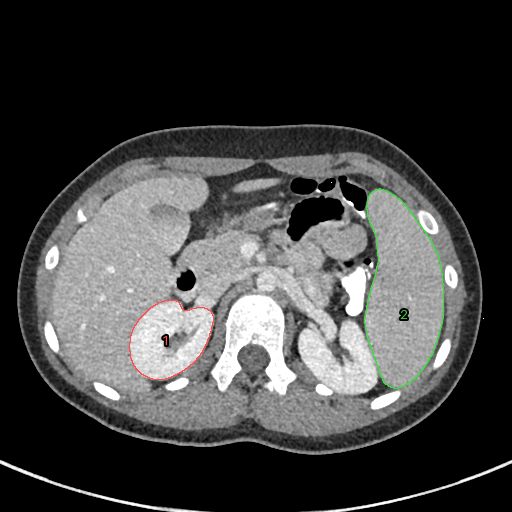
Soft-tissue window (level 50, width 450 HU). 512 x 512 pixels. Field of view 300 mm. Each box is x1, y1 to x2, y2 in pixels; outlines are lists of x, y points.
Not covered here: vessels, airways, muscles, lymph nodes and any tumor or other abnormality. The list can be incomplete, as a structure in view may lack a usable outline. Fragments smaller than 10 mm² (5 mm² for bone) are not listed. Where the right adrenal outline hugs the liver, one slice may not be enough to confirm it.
Pediatric CT, axial slice, 12 y, girl, contrast given.
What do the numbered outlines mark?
1: right kidney
2: spleen
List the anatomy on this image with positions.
The spinal canal is at outline [247, 345, 260, 346, 265, 349, 268, 353, 269, 362, 262, 371, 257, 373, 250, 373, 240, 365, 238, 360, 239, 353]. Liver at outline [176, 176, 201, 177, 207, 184, 208, 197, 191, 211, 175, 203, 155, 199, 148, 202, 141, 213, 143, 229, 150, 244, 170, 263, 166, 279, 169, 296, 143, 309, 131, 323, 126, 338, 129, 365, 151, 387, 145, 392, 130, 394, 101, 381, 81, 378, 61, 356, 59, 336, 50, 311, 52, 280, 64, 250, 74, 234, 119, 190, 140, 180]; outline [262, 178, 280, 178, 280, 180, 272, 186, 261, 189, 249, 191, 230, 190, 232, 187, 245, 180, 255, 180]; about 61.1 cm² on this slice. Gallbladder at outline [155, 201, 168, 202, 178, 206, 185, 210, 189, 217, 190, 224, 187, 235, 181, 247, 171, 256, 163, 255, 156, 249, 144, 227, 144, 210, 148, 204]; about 6.7 cm² on this slice. Spleen: outline [379, 188, 399, 198, 425, 231, 437, 252, 443, 283, 443, 318, 433, 352, 419, 374, 398, 388, 383, 382, 364, 323, 378, 262, 376, 237, 366, 205, 369, 194]; about 39.7 cm² on this slice. Stomach at outline [260, 205, 271, 206, 275, 215, 275, 220, 267, 227, 255, 231, 233, 227, 208, 236, 204, 236, 204, 226, 217, 215, 223, 212, 236, 212]; about 4.7 cm² on this slice. The pancreas is at outline [236, 229, 252, 232, 261, 236, 263, 239, 261, 245, 252, 239, 246, 239, 240, 244, 240, 253, 250, 262, 231, 271, 201, 279, 198, 265, 201, 255, 210, 243, 220, 234]; about 6.2 cm² on this slice. Duodenum at outline [207, 238, 211, 239, 196, 260, 197, 274, 200, 282, 199, 287, 191, 300, 186, 303, 183, 302, 176, 297, 168, 287, 170, 271, 175, 266, 182, 250, 190, 242, 196, 239]; about 5.1 cm² on this slice. Small intestine: outline [322, 194, 338, 197, 351, 219, 367, 235, 367, 244, 361, 253, 347, 259, 327, 257, 324, 260, 322, 267, 333, 274, 337, 283, 333, 300, 326, 308, 316, 305, 305, 295, 278, 255, 271, 237, 295, 199]; about 22.2 cm² on this slice. Large intestine: outline [337, 175, 351, 176, 366, 187, 368, 194, 364, 208, 365, 219, 359, 217, 340, 197, 335, 194, 316, 192, 304, 195, 294, 195, 288, 191, 288, 182, 293, 176, 332, 177]; outline [365, 256, 372, 256, 374, 258, 374, 272, 369, 285, 363, 311, 358, 315, 350, 316, 345, 314, 341, 308, 340, 286, 334, 273, 334, 266, 338, 261]; about 12.4 cm² on this slice. The right kidney is at outline [170, 299, 178, 301, 184, 310, 196, 307, 210, 310, 213, 315, 211, 331, 202, 352, 192, 364, 171, 377, 152, 379, 141, 374, 133, 365, 129, 351, 130, 335, 138, 319, 150, 307]; about 17.2 cm² on this slice. The left kidney is at outline [346, 320, 353, 321, 360, 328, 377, 373, 375, 384, 361, 393, 340, 393, 321, 382, 305, 365, 298, 350, 300, 333, 307, 324, 313, 323, 321, 332, 331, 352, 340, 361, 342, 355, 348, 352, 339, 342, 339, 330]; about 13.3 cm² on this slice. Skeleton: x1=44 y1=322 x2=58 y2=351; x1=45 y1=246 x2=58 y2=269; x1=78 y1=210 x2=86 y2=221; x1=94 y1=382 x2=119 y2=400; x1=166 y1=377 x2=188 y2=390; outline [258, 294, 270, 297, 283, 315, 283, 359, 287, 368, 295, 375, 283, 394, 274, 389, 271, 391, 266, 386, 271, 380, 265, 371, 270, 356, 261, 344, 250, 340, 239, 349, 237, 361, 241, 368, 224, 390, 218, 387, 212, 375, 212, 370, 224, 350, 225, 324, 231, 308, 240, 298]; x1=315 y1=383 x2=332 y2=395; outline [394, 391, 398, 391, 400, 393, 394, 401, 381, 408, 373, 409, 371, 407, 371, 403, 376, 398]; outline [420, 211, 427, 212, 435, 220, 437, 224, 436, 233, 430, 233, 426, 231, 421, 225, 418, 216, 418, 213]; x1=433 y1=339 x2=450 y2=367; x1=444 y1=265 x2=457 y2=288. Outer skin contour at outline [286, 124, 348, 126, 384, 138, 406, 153, 430, 177, 460, 215, 479, 264, 481, 316, 469, 360, 448, 396, 424, 419, 393, 437, 358, 449, 318, 455, 294, 453, 246, 441, 204, 447, 149, 441, 115, 431, 65, 401, 35, 367, 24, 343, 17, 307, 18, 276, 24, 250, 49, 204, 104, 153, 135, 136, 184, 126].